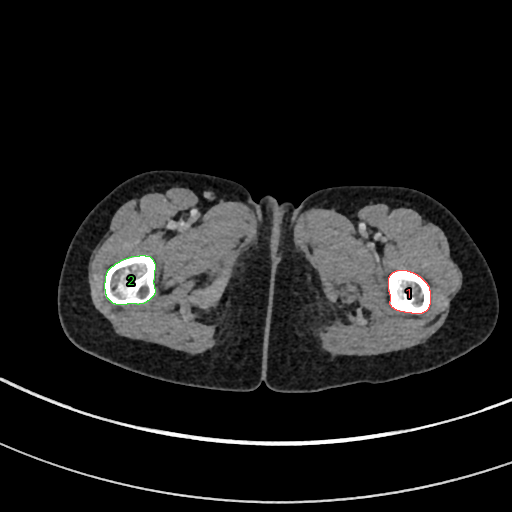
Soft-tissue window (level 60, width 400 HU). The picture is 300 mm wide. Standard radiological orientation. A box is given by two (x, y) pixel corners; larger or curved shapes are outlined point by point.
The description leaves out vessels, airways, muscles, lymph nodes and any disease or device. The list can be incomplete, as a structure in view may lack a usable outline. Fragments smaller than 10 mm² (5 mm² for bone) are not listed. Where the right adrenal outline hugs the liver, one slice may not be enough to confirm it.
Axial CT, female aged 9, with contrast.
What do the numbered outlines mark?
1: left proximal femur
2: right proximal femur
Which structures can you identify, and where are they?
[{"structure": "right proximal femur", "location": ["outline (139, 255) (150, 256) (155, 263) (153, 281) (155, 288) (154, 295) (146, 302) (139, 304) (112, 303) (106, 297) (104, 289) (107, 270) (122, 259)"]},
{"structure": "left proximal femur", "location": ["outline (396, 270) (407, 270) (413, 272) (427, 283) (430, 290) (430, 304) (426, 311) (422, 313) (411, 313) (399, 311) (391, 307) (389, 304) (390, 295) (388, 291) (388, 277)"]},
{"structure": "skin surface", "location": ["outline (156, 170) (217, 176) (235, 182) (255, 196) (290, 203) (337, 186) (397, 186) (422, 192) (458, 220) (484, 257) (497, 291) (495, 325) (477, 347) (430, 373) (313, 393) (282, 393) (268, 389) (216, 391) (187, 387) (145, 377) (98, 359) (78, 348) (60, 323) (57, 299) (64, 258) (81, 223) (106, 195) (126, 180)"]}]